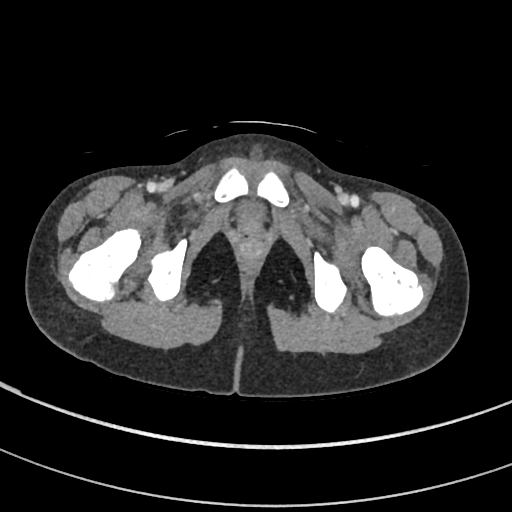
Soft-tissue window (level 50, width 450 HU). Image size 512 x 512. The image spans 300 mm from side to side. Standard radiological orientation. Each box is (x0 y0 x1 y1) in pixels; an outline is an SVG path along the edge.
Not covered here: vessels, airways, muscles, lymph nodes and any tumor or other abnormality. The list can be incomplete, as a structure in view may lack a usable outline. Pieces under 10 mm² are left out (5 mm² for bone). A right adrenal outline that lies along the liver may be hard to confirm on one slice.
Pediatric CT, axial slice, 9 y, female, contrast given.
On this slice:
Upper right femur: outline M126 229L139 231L140 246L135 259L120 274L117 281L118 288L114 295L109 300L102 301L91 299L80 293L69 277L77 259L85 252L102 244L114 233Z. The bladder is at (235 198 267 221). Rectum at (237 238 265 271). Upper left femur: outline M371 247L380 248L396 264L415 274L422 291V298L410 310L396 315H382L376 311L370 283L362 270V256Z. Remaining bones: (148 239 186 300); (214 168 247 202); (257 172 288 206); (314 252 346 312). Body surface (skin): outline M245 131L264 132L295 142L335 170L383 182L422 198L447 219L465 255L469 302L457 341L438 363L408 379L337 395H213L149 385L115 375L70 355L40 330L26 302V262L36 227L61 191L94 172L121 166L174 162L212 140Z.